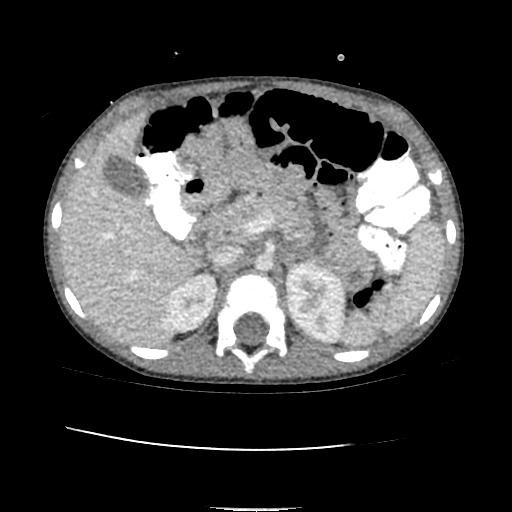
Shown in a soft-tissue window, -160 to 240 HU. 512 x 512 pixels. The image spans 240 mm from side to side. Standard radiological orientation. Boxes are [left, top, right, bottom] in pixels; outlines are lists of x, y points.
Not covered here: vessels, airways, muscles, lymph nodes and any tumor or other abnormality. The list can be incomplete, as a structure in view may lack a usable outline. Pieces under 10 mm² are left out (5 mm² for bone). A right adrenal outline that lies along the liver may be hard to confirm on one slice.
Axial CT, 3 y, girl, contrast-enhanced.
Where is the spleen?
Outline 426,221 436,222 441,227 444,242 442,266 431,295 416,316 397,331 364,346 344,345 341,335 347,316 354,311 366,312 375,297 396,283 406,264 412,232.
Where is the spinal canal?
At [235, 314, 267, 344].
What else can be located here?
Liver: outline 140,112 145,114 132,154 109,152 100,162 99,176 114,194 142,203 161,233 184,250 195,267 193,274 179,283 163,303 159,325 173,336 159,344 131,342 101,327 74,293 61,255 62,217 74,178 107,134
Gallbladder: [101, 153, 150, 200]
Large intestine: outline 235,89 255,93 248,113 243,117 223,117 210,122 197,133 189,135 178,153 181,165 193,175 181,189 180,203 196,220 183,239 177,240 164,231 146,204 152,183 135,158 144,122 148,114 162,104 196,94 212,98; outline 389,128 409,142 409,153 419,178 430,191 430,209 428,216 409,233 405,262 397,279 377,293 366,307 356,309 351,302 353,291 365,285 379,266 377,256 364,248 359,238 358,226 362,218 356,209 357,178 378,159
Right kidney: [161, 274, 216, 333]
Small intestine: outline 271,86 295,88 355,106 377,117 384,126 376,159 355,176 354,207 359,218 355,230 359,244 375,262 369,279 357,287 347,288 327,266 288,252 284,231 298,205 294,199 273,193 235,190 223,201 198,213 189,212 182,203 185,185 196,177 180,159 187,140 218,120 244,119 261,90
Duodenum: outline 219,208 223,208 223,212 215,222 212,229 211,259 207,265 199,266 191,258 185,247 186,237 192,227 197,222
Pancreas: outline 257,197 276,197 283,200 289,209 289,217 285,220 280,220 270,213 259,213 246,221 242,226 245,237 240,242 222,246 213,245 212,237 214,229 223,215 226,206 236,200
Left adrenal gland: [285, 258, 294, 267]
Left kidney: outline 298,262 310,262 326,268 341,282 345,297 344,318 339,338 333,343 319,341 307,334 296,324 290,314 286,279 289,269
Bones: [52, 204, 61, 227]; [65, 288, 84, 316]; [132, 346, 167, 359]; outline 247,275 265,278 275,289 276,305 283,314 285,353 282,355 277,347 266,342 270,325 256,311 246,311 234,321 235,341 232,345 226,346 220,355 216,352 219,338 218,317 227,305 227,295 230,287 236,279; [234, 349, 266, 371]; [335, 350, 367, 361]; [420, 296, 439, 323]; [429, 170, 441, 183]; [446, 220, 455, 243]
Skin surface: outline 225,77 313,80 380,94 407,110 442,155 453,178 462,214 461,271 451,301 437,325 399,359 372,373 327,383 283,386 184,383 152,378 128,369 90,344 65,316 48,277 43,231 52,183 73,143 111,103 130,91 153,84